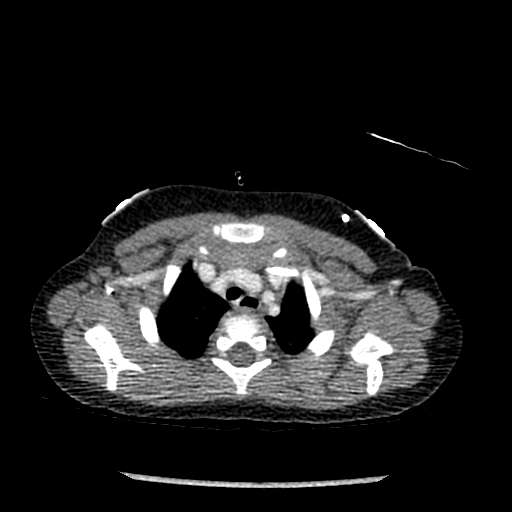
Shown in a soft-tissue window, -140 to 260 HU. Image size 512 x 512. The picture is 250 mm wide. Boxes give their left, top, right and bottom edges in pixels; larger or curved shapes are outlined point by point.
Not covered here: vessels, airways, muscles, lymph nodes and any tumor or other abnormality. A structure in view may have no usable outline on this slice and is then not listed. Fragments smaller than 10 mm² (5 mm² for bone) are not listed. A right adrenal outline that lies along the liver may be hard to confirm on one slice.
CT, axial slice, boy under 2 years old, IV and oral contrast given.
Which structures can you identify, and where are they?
[{"structure": "right lung", "location": ["outline (187, 267) (206, 291) (219, 297) (226, 304) (225, 310) (207, 336) (201, 352) (195, 356) (183, 355) (167, 344) (160, 335) (158, 327) (158, 319) (164, 305)"]},
{"structure": "thymus", "location": ["outline (215, 242) (238, 244) (266, 243) (269, 246) (269, 256) (265, 263) (257, 267) (226, 267) (214, 262) (210, 257) (209, 248)"]},
{"structure": "spinal canal", "location": ["outline (237, 342) (247, 342) (252, 347) (254, 352) (254, 359) (251, 364) (247, 366) (239, 366) (233, 364) (229, 360) (229, 349) (233, 344)"]},
{"structure": "esophagus", "location": ["left=234, top=294, right=261, bottom=312"]},
{"structure": "left lung", "location": ["outline (291, 282) (298, 284) (303, 291) (309, 312) (310, 325) (313, 331) (313, 336) (310, 341) (300, 351) (294, 353) (285, 351) (279, 345) (267, 320) (269, 317) (274, 317) (280, 312) (282, 299)"]},
{"structure": "skeleton", "location": ["outline (97, 325) (103, 326) (111, 334) (111, 336) (115, 339) (115, 342) (122, 356) (133, 364) (139, 366) (141, 369) (141, 371) (133, 369) (120, 370) (117, 373) (116, 388) (113, 390) (107, 388) (106, 369) (103, 365) (99, 365) (103, 362) (96, 350) (87, 342) (84, 335) (90, 328)", "outline (143, 307) (147, 308) (151, 312) (155, 322) (158, 340) (153, 345) (143, 336) (141, 331) (139, 322) (139, 312)", "left=164, top=265, right=179, bottom=293", "outline (213, 358) (225, 360) (237, 368) (246, 368) (255, 362) (265, 359) (269, 359) (270, 362) (248, 380) (245, 386) (245, 393) (237, 393) (237, 387) (233, 379) (213, 362)", "outline (244, 316) (247, 319) (254, 321) (254, 323) (257, 326) (257, 331) (253, 335) (255, 337) (263, 336) (265, 338) (265, 348) (259, 351) (252, 347) (246, 341) (238, 340) (223, 351) (219, 349) (216, 344) (217, 340) (221, 336) (229, 336) (226, 330) (226, 322) (231, 318) (238, 318)", "outline (223, 224) (255, 224) (263, 227) (263, 235) (260, 239) (253, 242) (230, 241) (222, 237) (221, 234) (218, 233) (219, 227) (220, 228)", "outline (302, 277) (311, 278) (313, 287) (319, 297) (320, 312) (316, 318) (314, 318) (310, 311) (304, 281)", "outline (328, 330) (333, 331) (333, 339) (331, 344) (326, 351) (317, 356) (309, 348) (309, 345) (319, 333)", "outline (367, 333) (371, 333) (389, 344) (392, 349) (390, 353) (381, 355) (377, 358) (382, 369) (382, 379) (377, 390) (373, 394) (370, 394) (367, 391) (368, 365) (366, 363) (357, 362) (350, 353) (352, 348)"]},
{"structure": "outer skin contour", "location": ["outline (175, 184) (314, 192) (335, 198) (366, 216) (409, 258) (431, 274) (454, 310) (462, 340) (449, 374) (426, 400) (407, 411) (383, 418) (332, 424) (136, 417) (86, 405) (70, 397) (51, 378) (37, 353) (31, 330) (34, 302) (46, 281) (88, 245) (106, 217) (121, 202) (141, 191)"]}]